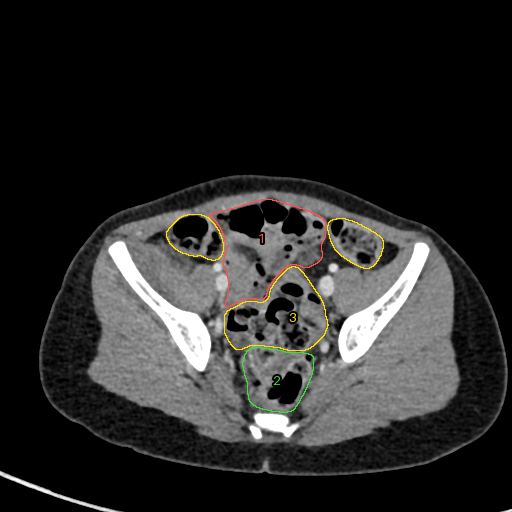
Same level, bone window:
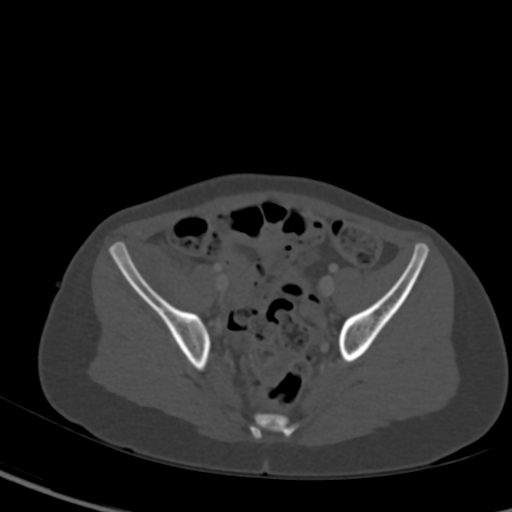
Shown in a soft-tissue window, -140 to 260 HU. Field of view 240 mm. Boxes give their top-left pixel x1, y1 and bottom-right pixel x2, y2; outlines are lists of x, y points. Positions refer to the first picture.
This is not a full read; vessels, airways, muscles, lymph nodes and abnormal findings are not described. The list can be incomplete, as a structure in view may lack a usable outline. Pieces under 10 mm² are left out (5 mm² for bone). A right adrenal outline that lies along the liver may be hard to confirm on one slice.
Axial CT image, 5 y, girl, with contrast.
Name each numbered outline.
1: small intestine
2: rectum
3: large intestine
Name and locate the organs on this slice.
[{"structure": "large intestine", "location": ["outline [187, 214, 204, 215, 215, 224, 223, 242, 223, 251, 218, 259, 211, 260, 200, 255, 188, 255, 178, 251, 169, 243, 166, 237, 166, 231, 179, 217]", "outline [291, 266, 298, 267, 304, 273, 323, 302, 328, 324, 324, 335, 305, 350, 263, 345, 235, 349, 224, 333, 226, 311, 245, 301, 264, 301, 276, 279]", "outline [336, 218, 345, 218, 357, 222, 382, 238, 383, 248, 381, 255, 373, 266, 369, 268, 360, 267, 341, 256, 334, 249, 329, 238, 327, 225, 330, 220]"]},
{"structure": "small intestine", "location": ["outline [261, 199, 284, 202, 322, 217, 325, 221, 322, 257, 309, 267, 288, 265, 273, 280, 263, 299, 245, 298, 226, 307, 225, 240, 209, 214]"]},
{"structure": "rectum", "location": ["outline [253, 347, 303, 352, 313, 356, 311, 377, 293, 410, 271, 411, 256, 407, 249, 401, 242, 361, 246, 351]"]},
{"structure": "bones", "location": ["outline [118, 241, 125, 244, 137, 270, 154, 291, 174, 307, 197, 314, 200, 318, 210, 338, 209, 357, 202, 370, 196, 369, 186, 359, 163, 320, 123, 276, 108, 251, 109, 247]", "x1=250 y1=425 x2=261 y2=438", "outline [259, 413, 282, 415, 287, 418, 286, 425, 288, 427, 292, 425, 296, 425, 296, 427, 288, 436, 286, 436, 281, 431, 275, 431, 265, 427, 261, 427, 256, 423, 255, 419, 255, 415]", "outline [418, 242, 424, 243, 429, 251, 405, 301, 367, 350, 352, 362, 345, 362, 338, 345, 339, 333, 344, 322, 352, 314, 365, 309, 379, 299, 395, 283, 408, 264, 414, 245]"]},
{"structure": "skin surface", "location": ["outline [235, 174, 300, 177, 341, 188, 427, 226, 462, 257, 489, 299, 510, 357, 510, 390, 497, 417, 483, 434, 429, 465, 399, 473, 336, 479, 233, 475, 170, 465, 114, 447, 69, 420, 51, 404, 39, 375, 40, 341, 60, 282, 87, 238, 106, 219, 126, 208, 192, 184]"]}]